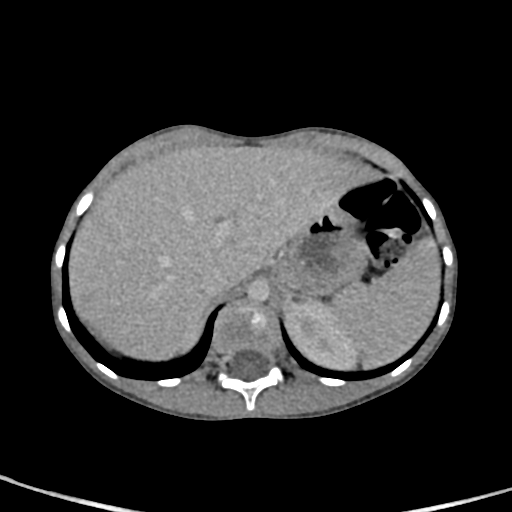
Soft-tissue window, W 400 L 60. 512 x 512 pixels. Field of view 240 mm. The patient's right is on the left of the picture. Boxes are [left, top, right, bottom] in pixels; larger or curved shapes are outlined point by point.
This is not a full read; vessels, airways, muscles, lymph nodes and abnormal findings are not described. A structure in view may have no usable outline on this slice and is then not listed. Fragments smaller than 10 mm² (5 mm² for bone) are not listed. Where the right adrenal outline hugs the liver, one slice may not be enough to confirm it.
Transverse CT slice, male, 7 years old, contrast given.
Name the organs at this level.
Right lung, liver, right kidney, right adrenal gland, spinal canal, pancreas, left adrenal gland, left kidney, stomach, left lung, spleen and large intestine.
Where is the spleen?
Outline 424,238 433,241 439,268 438,292 431,318 417,340 399,356 382,365 366,368 334,308 372,287 397,267.
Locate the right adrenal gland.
At [186, 299, 206, 324].
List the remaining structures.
Right lung: outline 66,286 69,303 75,319 91,339 108,356 118,362 134,364 136,366 166,366 173,364 189,356 196,349 204,337 209,320 211,319 211,336 207,350 194,369 176,377 141,379 139,377 121,375 99,361 82,344 72,330 64,303
Liver: outline 222,146 303,150 353,162 378,174 343,190 258,268 224,291 205,297 187,315 175,350 169,357 151,360 120,351 90,329 74,305 70,262 80,225 106,186 128,168 170,152
Right kidney: [178, 319, 201, 352]
Spinal canal: [230, 349, 265, 379]
Pancreas: [277, 260, 292, 283]; [332, 296, 345, 303]
Left adrenal gland: [282, 288, 307, 301]
Left kidney: outline 305,301 322,303 335,315 353,346 356,357 354,367 336,369 322,365 310,359 294,343 284,322 284,308 289,303
Stomach: outline 327,210 340,212 352,222 365,252 366,266 354,281 326,289 313,289 292,279 287,266 287,254 298,232 313,218
Left lung: outline 290,347 306,362 313,365 316,368 320,368 328,372 335,372 338,374 363,374 366,372 374,373 386,367 392,367 384,372 372,376 363,376 360,378 342,378 328,376 326,374 314,372 301,365
Large intestine: outline 384,175 393,178 411,199 422,217 423,227 398,264 379,269 371,264 356,224 337,207 336,200 347,189
Skeleton: [56, 245, 64, 266]; [58, 308, 69, 330]; [76, 193, 92, 214]; [97, 364, 116, 378]; [158, 378, 179, 386]; outline 273,368 277,368 279,370 281,379 279,379 273,385 264,387 257,393 253,402 252,409 247,408 246,399 241,392 231,388 224,387 219,378 220,374 224,374 228,378 238,379 243,382 252,382 267,376; [321, 378, 343, 386]; [391, 360, 411, 376]; [423, 199, 435, 218]; [438, 302, 448, 325]; [443, 247, 452, 265]
Outer skin contour: outline 177,125 198,125 250,136 298,128 333,128 365,138 395,156 436,206 456,255 453,314 445,335 428,360 401,384 363,403 326,415 290,419 203,420 180,417 140,404 99,380 76,355 58,324 53,278 58,238 78,195 117,153 148,134